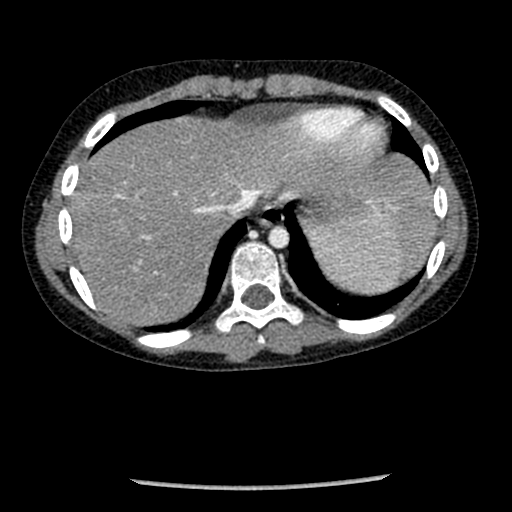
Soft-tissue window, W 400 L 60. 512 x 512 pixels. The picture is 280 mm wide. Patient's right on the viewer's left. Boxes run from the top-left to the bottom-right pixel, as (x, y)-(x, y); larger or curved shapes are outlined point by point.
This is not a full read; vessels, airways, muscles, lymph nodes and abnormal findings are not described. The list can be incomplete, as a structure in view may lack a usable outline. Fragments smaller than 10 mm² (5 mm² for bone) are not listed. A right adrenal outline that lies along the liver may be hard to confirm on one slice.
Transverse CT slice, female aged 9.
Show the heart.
Outline (320, 104) (356, 106) (380, 117) (388, 131) (388, 142) (382, 156) (354, 173) (321, 175) (300, 169) (269, 148) (265, 135) (274, 120) (298, 108).
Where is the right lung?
Outline (169, 102) (188, 102) (194, 103) (195, 106) (178, 115) (171, 115) (168, 117) (160, 117) (157, 119) (144, 121) (118, 133) (104, 143) (101, 143) (102, 139) (119, 122) (121, 122) (129, 116) (133, 116) (135, 114) (157, 108); outline (239, 222) (242, 222) (244, 224) (245, 230) (231, 247) (231, 252) (229, 254) (227, 265) (225, 267) (225, 272) (223, 274) (223, 278) (221, 280) (221, 283) (215, 296) (207, 306) (201, 307) (200, 305) (204, 300) (204, 296) (208, 288) (210, 270) (218, 246) (229, 231).
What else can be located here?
Spinal canal: (245, 284)-(270, 309)
Left lung: outline (288, 208) (319, 274) (335, 292) (347, 300) (361, 300) (364, 306) (369, 300) (391, 294) (394, 295) (394, 299) (382, 309) (370, 315) (343, 317) (328, 305) (309, 297) (290, 272) (290, 240) (292, 234) (286, 223); outline (394, 120) (396, 120) (407, 131) (407, 133) (419, 149) (422, 158) (422, 164) (420, 164) (407, 153) (395, 149) (393, 147) (392, 135) (394, 132)
Esophagus: (257, 207)-(282, 227)
Liver: outline (181, 117) (264, 121) (263, 139) (267, 148) (294, 168) (318, 177) (355, 175) (390, 153) (409, 158) (425, 177) (433, 204) (434, 233) (424, 263) (400, 282) (404, 271) (402, 235) (392, 213) (384, 205) (370, 205) (332, 220) (320, 221) (312, 214) (308, 201) (297, 193) (282, 193) (266, 199) (261, 197) (258, 189) (243, 189) (238, 199) (225, 208) (234, 221) (217, 238) (203, 291) (188, 313) (150, 326) (132, 325) (111, 317) (96, 301) (76, 255) (72, 206) (79, 178) (90, 159) (122, 134) (146, 124)
Spleen: outline (378, 206) (389, 213) (397, 227) (402, 248) (401, 275) (394, 286) (381, 293) (348, 291) (326, 276) (305, 230) (310, 225) (332, 222)
Bones: (58, 209)-(71, 243); (61, 165)-(78, 195); outline (72, 267) (75, 268) (84, 278) (90, 291) (95, 306) (94, 308) (90, 307) (84, 301) (73, 284) (70, 276) (70, 269); outline (111, 113) (114, 115) (114, 122) (112, 125) (93, 145) (87, 147) (84, 142) (89, 131) (99, 120); (139, 330)-(189, 348); outline (254, 243) (271, 251) (277, 265) (281, 298) (290, 307) (299, 311) (301, 320) (292, 323) (284, 317) (274, 317) (261, 327) (245, 320) (239, 320) (234, 322) (228, 331) (222, 331) (216, 321) (234, 300) (232, 284) (234, 257) (239, 248) with a hole (258, 282) (266, 285) (275, 295) (275, 299) (265, 308) (254, 310) (244, 305) (240, 301) (240, 296) (249, 285); outline (388, 314) (394, 316) (392, 321) (386, 326) (369, 333) (360, 334) (348, 332) (339, 326) (340, 320) (360, 321); outline (380, 97) (387, 98) (398, 105) (407, 114) (410, 123) (408, 125) (404, 124) (383, 107) (379, 101); (423, 144)-(438, 172); outline (441, 241) (444, 243) (444, 253) (437, 269) (429, 277) (427, 272) (427, 263) (432, 250); (433, 187)-(447, 217)
Skin surface: outline (196, 59) (349, 60) (378, 68) (417, 94) (438, 117) (457, 147) (467, 168) (477, 205) (475, 262) (467, 285) (455, 304) (426, 327) (374, 349) (315, 364) (247, 371) (196, 371) (148, 363) (105, 349) (63, 325) (45, 305) (34, 286) (22, 248) (23, 207) (36, 170) (65, 119) (98, 87) (141, 67)